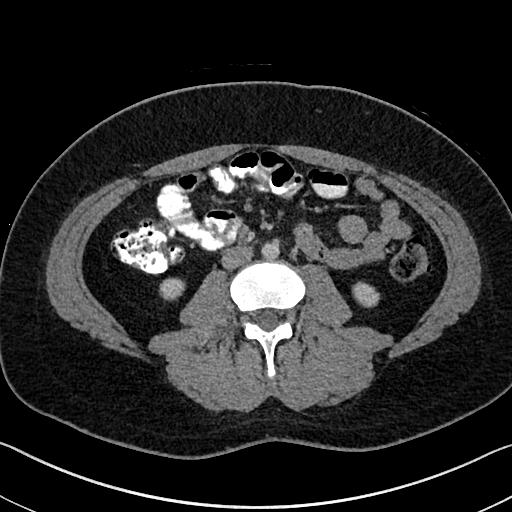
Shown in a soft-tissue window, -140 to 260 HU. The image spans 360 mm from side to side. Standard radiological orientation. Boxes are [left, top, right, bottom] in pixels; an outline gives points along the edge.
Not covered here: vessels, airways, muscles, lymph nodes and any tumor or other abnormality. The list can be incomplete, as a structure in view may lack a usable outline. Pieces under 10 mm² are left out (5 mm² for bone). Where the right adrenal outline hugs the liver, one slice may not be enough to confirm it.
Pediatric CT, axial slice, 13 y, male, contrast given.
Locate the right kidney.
Outline 170,276 178,276 183,278 186,282 186,286 183,292 176,299 164,305 161,302 161,297 158,291 161,283.
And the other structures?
Spinal canal: outline 265,309 275,313 278,318 277,326 270,331 264,330 260,327 258,323 260,313
Small intestine: outline 264,149 282,154 303,175 304,185 293,201 254,191 250,185 252,177 239,178 237,181 241,189 233,194 220,193 213,179 207,177 189,195 199,221 206,211 214,208 228,208 242,216 237,239 232,246 218,251 200,249 156,211 160,187 174,183 178,176 195,170 203,172 211,164 225,165 244,151; outline 358,176 371,177 388,198 398,201 398,216 413,228 413,233 405,238 390,239 384,247 387,258 383,261 350,269 333,269 310,258 297,247 293,238 294,225 301,220 310,222 330,250 343,247 361,248 361,242 355,245 345,242 337,230 337,222 344,215 361,216 370,232 377,230 382,223 378,202 354,189 354,181; outline 312,166 317,166 326,170 344,172 347,174 349,178 348,193 344,197 335,200 324,199 318,195 310,185 306,176 307,169
Large intestine: outline 149,216 164,218 175,231 176,243 185,250 183,260 179,265 169,267 160,274 147,273 121,263 110,252 110,242 116,232 126,228 134,228 142,219; outline 411,236 419,236 425,242 432,263 432,270 428,276 421,277 411,283 405,284 393,278 389,270 389,263 400,250 404,241
Left kidney: outline 359,280 365,280 369,282 375,286 379,291 380,301 376,307 368,309 360,307 355,303 350,288 355,282
Bones: outline 260,263 277,263 292,270 303,283 303,296 293,306 287,308 265,306 252,310 240,309 231,296 230,286 240,272; outline 247,323 256,325 265,332 271,332 278,326 285,323 288,323 291,327 292,334 288,338 279,339 273,348 273,368 275,372 271,376 268,374 266,353 264,351 263,346 257,339 248,338 245,334 245,325
Skin surface: outline 245,80 337,86 390,102 440,129 483,167 511,210 510,390 451,425 383,449 339,451 268,441 201,459 159,457 94,439 36,413 16,396 0,369 1,250 24,199 38,178 78,137 118,110 179,88